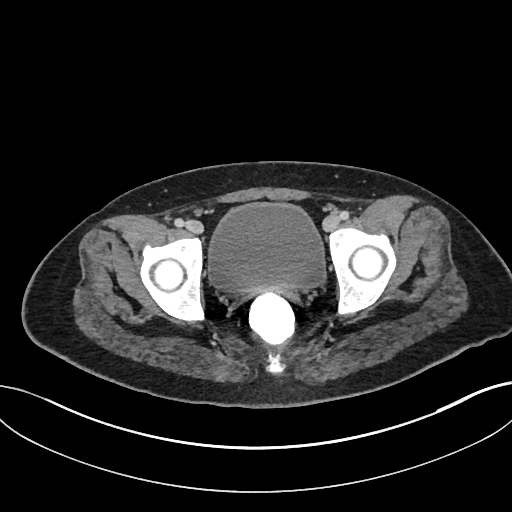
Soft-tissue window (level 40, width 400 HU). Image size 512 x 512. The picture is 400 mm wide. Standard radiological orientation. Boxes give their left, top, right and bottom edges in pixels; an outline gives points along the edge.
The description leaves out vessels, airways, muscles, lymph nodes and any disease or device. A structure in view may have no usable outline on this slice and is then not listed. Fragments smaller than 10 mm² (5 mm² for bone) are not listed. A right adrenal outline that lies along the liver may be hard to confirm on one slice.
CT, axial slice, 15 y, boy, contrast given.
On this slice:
- Bladder: outline (253, 202) (291, 204) (305, 211) (323, 245) (325, 279) (321, 284) (243, 293) (225, 292) (210, 284) (208, 251) (216, 226) (232, 208)
- Rectum: outline (265, 293) (272, 293) (281, 297) (288, 303) (293, 312) (294, 330) (281, 343) (271, 343) (267, 341) (249, 324) (249, 311) (252, 302)
- Head of the right femur: outline (171, 259) (174, 260) (180, 266) (182, 271) (182, 279) (175, 288) (165, 290) (156, 284) (154, 279) (154, 271) (161, 262)
- Head of the left femur: outline (364, 247) (368, 247) (377, 251) (382, 259) (381, 270) (371, 278) (359, 276) (352, 267) (352, 260) (355, 254) (358, 250)
- Remaining bones: outline (187, 238) (197, 238) (201, 244) (199, 302) (203, 318) (195, 320) (181, 319) (166, 312) (152, 297) (140, 275) (144, 257) (143, 251) (146, 246) (159, 247) with a hole (171, 258) (181, 266) (183, 279) (175, 289) (165, 291) (155, 284) (153, 271) (161, 261); left=270, top=357, right=281, bottom=371; outline (344, 228) (354, 228) (370, 235) (384, 235) (393, 250) (395, 266) (382, 292) (373, 303) (353, 312) (340, 313) (338, 311) (340, 287) (332, 260) (329, 236) with a hole (364, 246) (377, 250) (383, 259) (382, 270) (371, 279) (359, 277) (351, 267) (354, 254)
- Body surface (skin): outline (271, 160) (339, 164) (384, 172) (412, 182) (455, 207) (510, 267) (511, 332) (471, 347) (384, 389) (336, 401) (281, 409) (184, 403) (134, 391) (79, 369) (41, 348) (28, 336) (22, 323) (26, 287) (49, 251) (87, 217) (125, 192) (165, 176) (220, 164)